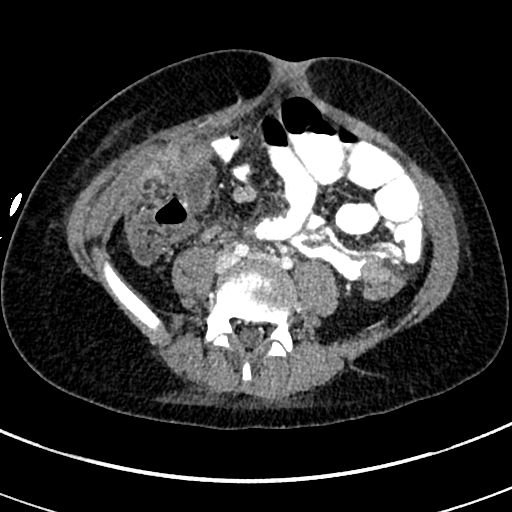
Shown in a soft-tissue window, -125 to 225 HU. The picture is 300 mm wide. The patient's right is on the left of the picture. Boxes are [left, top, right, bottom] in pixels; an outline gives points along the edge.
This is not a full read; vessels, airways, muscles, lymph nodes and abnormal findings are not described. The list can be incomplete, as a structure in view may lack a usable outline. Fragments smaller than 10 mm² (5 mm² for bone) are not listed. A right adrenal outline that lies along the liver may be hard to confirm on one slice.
Pediatric CT, axial slice, boy, 7 years old, with contrast.
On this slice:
[{"structure": "small bowel", "location": ["outline 226,130 240,132 245,138 229,166 251,165 248,177 256,198 247,203 236,203 232,192 237,179 219,157 214,157 212,161 216,172 211,199 198,213 200,226 195,232 177,242 158,232 142,233 128,240 124,226 126,210 167,150 183,140", "outline 289,94 309,98 331,119 393,157 409,175 421,199 425,224 423,256 413,268 378,281 353,282 324,260 308,258 288,243 251,239 248,227 252,223 277,213 289,204 284,195 283,181 268,161 255,122 268,105 with a hole 343,177 370,189 375,205 364,201 343,203 336,215 338,225 346,233 363,235 381,221 394,234 392,243 379,241 362,249 348,248 326,219 313,209 318,188"]},
{"structure": "large bowel", "location": ["[130, 234, 169, 267]", "[362, 276, 407, 301]"]},
{"structure": "bone", "location": ["outline 107,265 119,280 157,318 158,323 154,328 150,327 134,314 113,291 105,274 105,267", "outline 242,274 245,277 249,274 257,274 260,277 261,284 251,291 251,296 258,303 266,304 270,311 272,308 287,311 287,331 292,346 289,351 283,349 284,356 269,354 273,342 284,346 279,340 271,338 278,325 270,321 246,320 234,316 228,320 232,330 222,334 227,338 227,346 216,345 212,339 206,338 207,319 216,304 218,292 225,283 233,278 237,280", "[242, 363, 250, 380]"]},
{"structure": "body surface (skin)", "location": ["outline 226,49 256,50 290,60 336,56 369,64 403,85 444,129 465,160 487,206 510,284 510,328 496,356 481,372 434,397 362,419 322,427 221,431 149,421 97,407 53,386 22,358 1,322 0,274 1,259 22,207 28,200 29,190 79,123 100,103 164,66 205,52"]}]